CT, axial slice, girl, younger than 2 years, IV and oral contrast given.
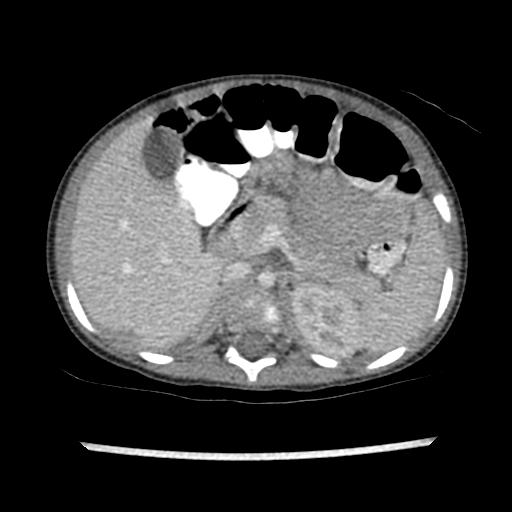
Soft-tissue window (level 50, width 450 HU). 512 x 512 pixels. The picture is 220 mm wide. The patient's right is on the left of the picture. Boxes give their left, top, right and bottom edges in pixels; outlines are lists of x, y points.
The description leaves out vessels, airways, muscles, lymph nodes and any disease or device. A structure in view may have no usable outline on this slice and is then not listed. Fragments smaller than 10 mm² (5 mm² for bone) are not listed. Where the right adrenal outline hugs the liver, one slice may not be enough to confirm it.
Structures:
| Structure | Location |
|---|---|
| Liver | outline (142, 117) (149, 118) (154, 125) (142, 143) (143, 165) (150, 174) (173, 183) (179, 197) (189, 206) (202, 244) (225, 253) (217, 304) (180, 339) (136, 336) (100, 323) (81, 300) (74, 279) (72, 235) (82, 186) (114, 140) |
| Gallbladder | outline (161, 130) (172, 132) (179, 140) (179, 165) (177, 170) (172, 175) (166, 177) (158, 177) (154, 175) (146, 166) (143, 159) (143, 143) (146, 138) (150, 134) |
| Small intestine | outline (253, 84) (280, 84) (319, 94) (386, 129) (405, 149) (419, 174) (420, 188) (413, 203) (409, 232) (405, 236) (373, 241) (367, 246) (363, 261) (334, 264) (296, 228) (285, 196) (261, 195) (254, 201) (251, 197) (244, 197) (225, 211) (210, 227) (206, 243) (204, 228) (194, 218) (191, 206) (176, 190) (176, 176) (182, 158) (180, 142) (172, 131) (154, 129) (151, 120) (161, 109) (233, 86) |
| Duodenum | outline (244, 198) (251, 198) (253, 200) (254, 209) (252, 213) (246, 220) (232, 231) (231, 242) (228, 248) (210, 249) (207, 246) (207, 234) (211, 227) (225, 212) |
| Pancreas | outline (270, 196) (279, 196) (288, 204) (295, 232) (329, 265) (329, 272) (320, 271) (302, 256) (287, 241) (276, 223) (269, 223) (260, 231) (247, 249) (240, 250) (234, 246) (234, 234) (243, 220) (255, 212) (256, 201) (259, 198) |
| Spinal canal | outline (250, 330) (255, 330) (261, 333) (265, 341) (265, 352) (259, 359) (256, 360) (248, 360) (244, 358) (238, 349) (238, 341) (240, 337) (245, 332) |
| Left kidney | outline (304, 284) (336, 290) (353, 298) (359, 313) (362, 333) (362, 343) (353, 355) (332, 355) (306, 341) (291, 310) (291, 293) (296, 286) |
| Spleen | outline (424, 200) (431, 204) (439, 218) (444, 248) (443, 278) (433, 319) (410, 341) (390, 351) (373, 351) (362, 337) (360, 304) (391, 287) (408, 255) (418, 210) |
| Large intestine | outline (393, 238) (400, 238) (403, 240) (405, 244) (403, 253) (394, 263) (393, 267) (386, 275) (376, 275) (371, 273) (368, 268) (368, 250) (370, 246) (377, 242) (386, 241) |
| Bones | outline (69, 284) (73, 288) (83, 312) (93, 329) (92, 330) (84, 326) (75, 315) (68, 297) (67, 288); left=140, top=352, right=172, bottom=363; outline (230, 348) (233, 348) (240, 357) (251, 363) (263, 358) (274, 358) (275, 361) (274, 363) (263, 367) (256, 374) (255, 379) (251, 381) (247, 373) (242, 368) (228, 360) (229, 359) (226, 354); left=312, top=354, right=336, bottom=367; left=368, top=347, right=405, bottom=369; left=433, top=194, right=450, bottom=221; left=435, top=269, right=453, bottom=319 |
| Skin surface | outline (240, 75) (291, 75) (362, 92) (412, 122) (439, 157) (451, 179) (463, 214) (467, 275) (461, 302) (449, 328) (441, 340) (410, 367) (365, 383) (305, 393) (184, 387) (155, 381) (106, 361) (86, 347) (64, 320) (48, 278) (46, 232) (54, 195) (72, 159) (107, 122) (137, 102) (185, 84) |